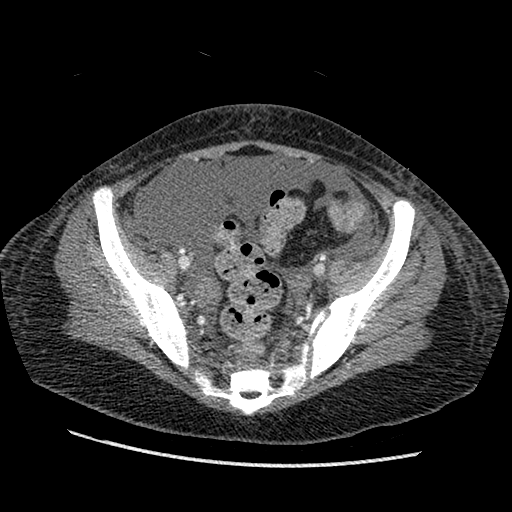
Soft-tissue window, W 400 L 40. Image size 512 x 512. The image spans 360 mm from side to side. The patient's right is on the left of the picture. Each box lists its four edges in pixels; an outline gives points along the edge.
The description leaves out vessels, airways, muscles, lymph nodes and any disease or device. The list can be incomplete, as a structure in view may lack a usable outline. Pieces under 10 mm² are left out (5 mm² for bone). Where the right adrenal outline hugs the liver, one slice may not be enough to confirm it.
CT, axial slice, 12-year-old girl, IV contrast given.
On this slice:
Large bowel: outline (226, 220) (235, 221) (243, 228) (245, 235) (260, 247) (266, 262) (281, 279) (282, 296) (273, 305) (264, 307) (229, 301) (228, 288) (215, 271) (215, 258) (218, 251) (214, 246) (216, 230); left=259, top=188, right=307, bottom=254; left=326, top=197, right=364, bottom=231
Rectum: left=221, top=304, right=271, bottom=353
Bone: outline (101, 189) (109, 190) (112, 195) (114, 223) (131, 264) (145, 280) (162, 286) (175, 305) (185, 331) (187, 366) (170, 359) (153, 340) (141, 321) (141, 315) (128, 290) (115, 276) (103, 254) (94, 204) (94, 195); outline (305, 346) (308, 348) (305, 353) (304, 381) (300, 385) (293, 387) (292, 394) (278, 396) (267, 405) (249, 413) (233, 406) (227, 398) (206, 394) (202, 389) (203, 386) (196, 380) (196, 375) (198, 378) (202, 375) (217, 392) (230, 394) (232, 392) (230, 389) (232, 374) (242, 371) (261, 370) (268, 373) (268, 384) (272, 388) (268, 389) (266, 394) (268, 396) (274, 393) (276, 394) (281, 390) (287, 377) (280, 371) (283, 368) (298, 367) (302, 364) with a hole (243, 389) (259, 389) (262, 392) (262, 396) (258, 400) (244, 400) (239, 395); outline (399, 201) (407, 202) (414, 212) (408, 249) (402, 266) (373, 301) (342, 354) (328, 367) (310, 377) (314, 354) (313, 340) (323, 323) (321, 321) (311, 333) (314, 320) (321, 312) (325, 320) (330, 315) (329, 307) (332, 302) (359, 291) (373, 277) (390, 246) (395, 225) (394, 205)
Body surface (skin): outline (244, 103) (298, 108) (357, 134) (436, 192) (487, 248) (509, 286) (509, 298) (489, 359) (476, 384) (466, 395) (429, 415) (398, 425) (376, 427) (344, 439) (307, 445) (269, 446) (183, 437) (138, 427) (52, 393) (32, 378) (16, 344) (1, 295) (1, 246) (46, 211) (80, 178) (152, 132) (200, 110)